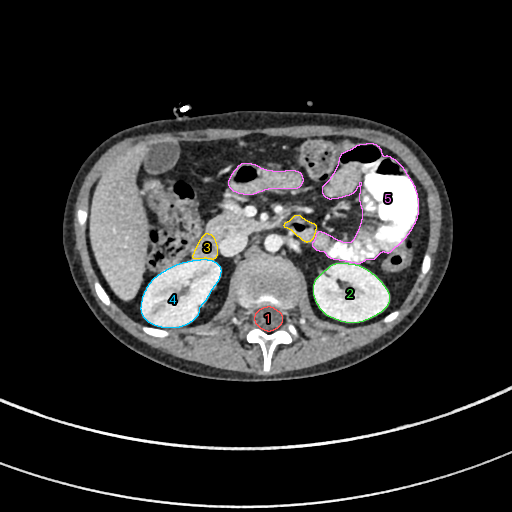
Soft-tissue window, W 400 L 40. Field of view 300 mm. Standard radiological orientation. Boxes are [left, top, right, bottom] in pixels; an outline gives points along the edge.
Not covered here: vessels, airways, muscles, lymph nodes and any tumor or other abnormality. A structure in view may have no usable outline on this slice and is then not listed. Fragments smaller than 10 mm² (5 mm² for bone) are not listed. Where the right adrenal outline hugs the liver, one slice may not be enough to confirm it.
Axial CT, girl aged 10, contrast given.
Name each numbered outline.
1: vertebral canal
2: left kidney
3: duodenum
4: right kidney
5: small bowel
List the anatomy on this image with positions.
Vertebral canal: [254, 306, 282, 331]
Liver: outline 140,142 145,145 137,169 136,186 146,217 147,254 137,291 132,299 124,301 110,286 94,256 90,212 94,191 108,165 123,151
Gallbladder: [144, 139, 180, 174]
Pancreas: outline 225,211 231,212 238,216 248,219 254,219 261,222 270,222 270,225 266,229 255,230 247,234 231,235 224,237 220,241 218,241 213,233 206,231 205,229 208,222 213,217
Duodenum: [192, 233, 217, 259]; outline 294,215 300,215 306,220 316,225 314,236 310,241 306,242 302,240 290,229 284,227 284,223
Small bowel: [228, 163, 303, 194]; outline 366,143 376,144 384,156 390,156 403,167 417,193 417,218 406,237 388,253 383,251 374,259 360,263 333,259 316,250 312,242 318,231 343,242 354,238 362,218 360,187 349,195 329,199 323,195 322,186 334,172 341,153
Large bowel: outline 150,177 162,182 168,178 190,183 196,191 197,208 204,224 203,231 192,249 178,262 159,272 154,272 147,266 148,255 153,247 149,241 148,227 156,224 158,220 148,206 144,188 144,182; [298, 139, 353, 181]; [381, 239, 413, 272]
Right kidney: outline 200,259 216,262 221,272 218,281 199,308 198,315 189,323 179,327 161,327 148,322 143,317 140,307 144,291 151,280 176,264
Left kidney: outline 335,263 359,265 374,274 389,293 387,306 376,315 359,322 340,321 326,315 315,301 313,284 324,270
Bone: [78, 210, 86, 223]; [95, 283, 109, 304]; [143, 328, 167, 337]; outline 253,329 259,329 268,335 279,330 283,330 287,332 291,338 291,341 289,343 278,343 275,346 270,360 270,367 267,371 264,370 264,356 261,346 257,342 249,342 247,340 248,333; [258, 296, 278, 303]; [385, 312, 397, 321]; [422, 256, 429, 273]
Body surface (skin): outline 238,110 345,114 372,120 410,138 437,169 449,199 453,221 447,267 421,314 394,341 370,357 330,373 299,379 227,381 198,377 153,361 125,345 98,320 78,290 64,251 62,222 68,194 84,161 105,140 139,124 183,121